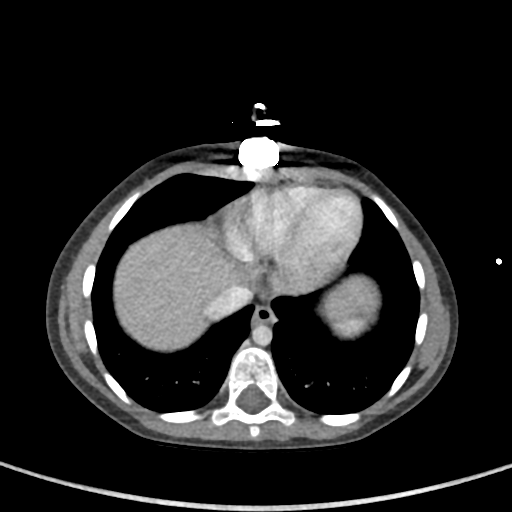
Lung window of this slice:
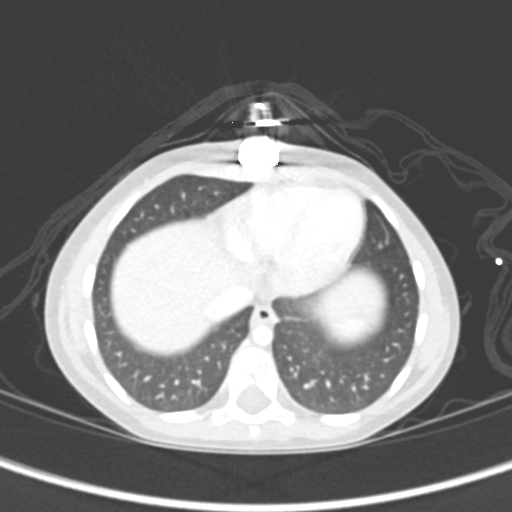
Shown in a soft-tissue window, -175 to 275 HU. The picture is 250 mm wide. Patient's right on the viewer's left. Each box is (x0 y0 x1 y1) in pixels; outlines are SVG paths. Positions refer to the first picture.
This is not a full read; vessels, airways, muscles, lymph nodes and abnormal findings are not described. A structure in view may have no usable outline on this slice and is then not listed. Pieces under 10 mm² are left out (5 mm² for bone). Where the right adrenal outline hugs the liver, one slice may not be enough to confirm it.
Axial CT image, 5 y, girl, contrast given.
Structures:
The right lung is at outline M181 174L248 182L250 187L204 217L167 223L125 246L111 274L109 296L115 323L139 350L171 356L189 350L214 327L246 307L251 314L249 330L231 354L227 372L213 396L192 409L158 411L139 403L106 366L94 326L92 289L98 262L114 229L145 194Z. The liver is at outline M183 223L199 224L215 232L228 252L252 275L255 294L245 305L213 320L187 345L173 350L151 349L136 341L120 320L114 299L116 272L132 244Z; (322 275 379 321). Heart at outline M276 186L345 188L359 200L361 230L344 268L310 291L289 294L270 287L228 247L225 218L231 204L248 192Z. Spinal canal: (238 384 266 413). Esophagus at (255 307 272 322). Left lung: outline M365 199L370 200L395 229L409 257L419 294L413 346L388 389L371 404L348 413H320L297 402L278 374L272 355V340L279 318L273 304L280 299H304L312 316L332 339L341 343L356 342L376 329L385 303L382 286L365 270L350 268L364 230Z. The stomach is at (330 318 367 337). Skeleton: (82 266 94 294); (84 322 95 350); (106 376 126 400); outline M133 196H135V198L127 211L113 226H111L110 223L114 215L124 203Z; (163 412 195 422); outline M252 348L262 351L269 357L277 382L275 400L293 417L289 424L277 419H268L259 423L257 425L258 432L255 435L250 431L251 426L243 421L231 419L222 424H216L212 418L214 412L223 408L228 402L230 396L229 379L234 360L242 350Z with a hole M252 380L272 400L268 407L253 415L244 412L235 403L239 393Z; (243 169 264 179); (323 414 356 425); outline M377 199L383 202L391 211L395 217L396 223H393L386 216L377 203Z; (391 369 408 392); (414 263 423 285); (416 315 427 341). The outer skin contour is at outline M254 136H266L292 146L329 152L366 168L418 221L451 279L457 304V337L453 354L440 380L407 412L343 447L299 452H233L177 448L150 442L116 422L85 397L66 376L50 345L46 328L50 277L67 241L92 209L127 176L163 154L189 146L231 143Z.